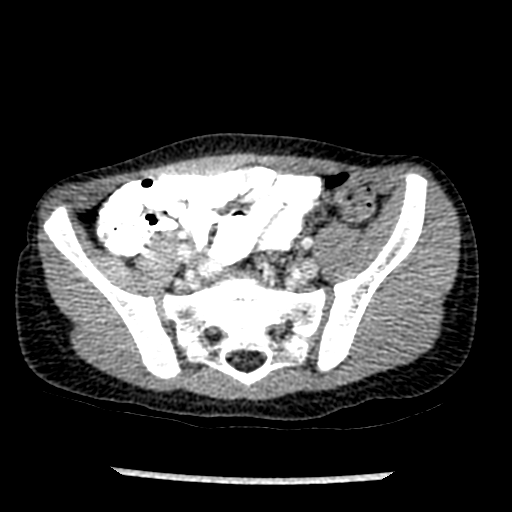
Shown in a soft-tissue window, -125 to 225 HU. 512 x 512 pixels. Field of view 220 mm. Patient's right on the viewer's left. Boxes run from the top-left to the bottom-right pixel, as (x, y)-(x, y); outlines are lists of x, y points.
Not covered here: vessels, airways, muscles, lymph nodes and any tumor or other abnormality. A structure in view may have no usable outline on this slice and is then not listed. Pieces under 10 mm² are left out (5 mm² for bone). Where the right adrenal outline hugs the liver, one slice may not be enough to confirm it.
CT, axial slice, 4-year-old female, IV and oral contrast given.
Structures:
| Label | Position |
|---|---|
| Small bowel | outline (248, 165) (319, 177) (317, 208) (291, 249) (284, 252) (253, 250) (223, 265) (198, 252) (187, 233) (175, 228) (161, 231) (130, 257) (113, 255) (102, 245) (96, 230) (96, 218) (109, 196) (121, 186) (155, 175) (217, 175); area 29.0 cm² |
| Large bowel | (320, 169)-(378, 222); area 4.2 cm² |
| Bone | outline (60, 207) (65, 209) (83, 253) (112, 285) (134, 295) (153, 298) (157, 316) (172, 345) (179, 368) (174, 376) (163, 378) (147, 368) (131, 332) (111, 302) (54, 244) (44, 224); outline (231, 277) (253, 279) (259, 287) (289, 293) (323, 290) (325, 298) (319, 323) (305, 339) (307, 348) (300, 363) (270, 370) (246, 384) (206, 362) (189, 359) (188, 347) (178, 343) (177, 323) (165, 315) (164, 296) (189, 295) (217, 286) with a hole (281, 322) (285, 322) (292, 331) (285, 340) (276, 343) (263, 334) (267, 325) with a hole (210, 324) (219, 325) (223, 335) (209, 347) (202, 348) (196, 339) with a hole (246, 346) (262, 350) (268, 357) (260, 368) (249, 373) (235, 370) (224, 359) (228, 351); outline (409, 174) (417, 174) (426, 181) (424, 214) (418, 239) (375, 289) (360, 318) (347, 354) (334, 366) (322, 370) (318, 365) (320, 343) (335, 298) (334, 286) (355, 278) (368, 268) (388, 242) (402, 212) (406, 177) |
| Body surface (skin) | outline (222, 132) (288, 135) (366, 152) (412, 155) (431, 162) (449, 178) (469, 215) (479, 262) (479, 302) (473, 341) (465, 360) (449, 379) (415, 397) (371, 401) (324, 417) (287, 422) (189, 417) (101, 401) (59, 389) (30, 368) (18, 342) (14, 288) (28, 222) (42, 195) (52, 185) (73, 174) (119, 162) (185, 138) |